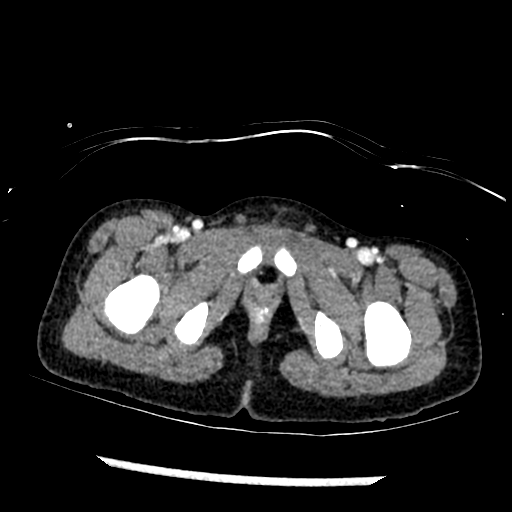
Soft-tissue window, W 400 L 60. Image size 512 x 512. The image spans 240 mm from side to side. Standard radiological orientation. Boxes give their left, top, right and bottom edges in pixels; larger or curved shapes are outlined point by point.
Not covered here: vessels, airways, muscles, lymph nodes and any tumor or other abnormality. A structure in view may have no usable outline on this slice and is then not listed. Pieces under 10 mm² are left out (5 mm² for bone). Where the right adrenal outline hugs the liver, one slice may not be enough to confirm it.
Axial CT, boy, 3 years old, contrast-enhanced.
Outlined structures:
| Label | Position |
|---|---|
| Rectum | left=250, top=307, right=270, bottom=322 |
| Upper right femur | outline (140, 275) (150, 275) (157, 280) (160, 299) (152, 314) (141, 328) (134, 334) (128, 334) (118, 329) (110, 321) (104, 309) (104, 303) (109, 293) (116, 287); area 5.2 cm² |
| Upper left femur | outline (377, 301) (391, 304) (402, 317) (410, 332) (410, 345) (407, 355) (395, 365) (374, 365) (367, 355) (364, 315) (366, 309); area 5.4 cm² |
| Remaining bones | outline (202, 302) (205, 302) (207, 304) (208, 314) (201, 335) (194, 343) (186, 344) (181, 342) (174, 332) (174, 328) (187, 311); left=237, top=246, right=262, bottom=271; left=274, top=248, right=296, bottom=275; outline (318, 312) (321, 312) (334, 322) (338, 326) (342, 336) (342, 348) (340, 352) (337, 355) (330, 358) (323, 357) (319, 353) (315, 345) (314, 322) |
| Body surface (skin) | outline (258, 196) (295, 200) (354, 230) (419, 240) (449, 254) (467, 276) (476, 305) (481, 364) (473, 384) (445, 403) (392, 421) (353, 425) (270, 423) (245, 416) (215, 418) (170, 411) (72, 383) (46, 368) (38, 351) (42, 314) (68, 246) (91, 216) (111, 204) (130, 199) (155, 199) (195, 212) (211, 212) (238, 200) |